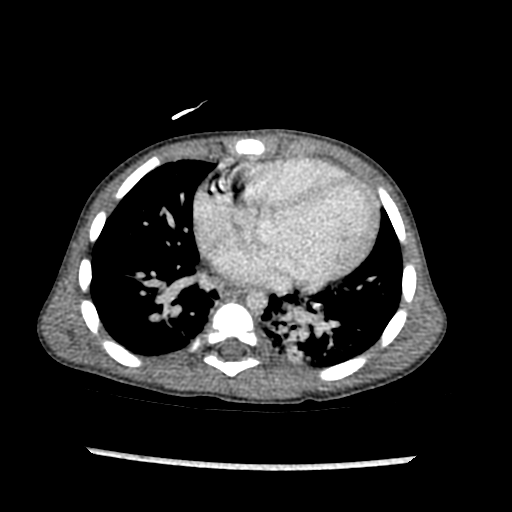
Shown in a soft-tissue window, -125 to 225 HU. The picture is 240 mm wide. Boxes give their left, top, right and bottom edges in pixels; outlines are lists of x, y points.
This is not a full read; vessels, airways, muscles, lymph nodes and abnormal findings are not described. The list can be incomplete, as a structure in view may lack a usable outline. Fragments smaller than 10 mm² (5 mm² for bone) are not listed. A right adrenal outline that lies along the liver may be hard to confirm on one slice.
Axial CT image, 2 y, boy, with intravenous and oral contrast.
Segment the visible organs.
The right lung is at outline (182, 160) (205, 162) (212, 166) (193, 191) (190, 226) (183, 225) (180, 229) (193, 236) (197, 251) (193, 271) (170, 281) (159, 277) (154, 269) (112, 273) (140, 285) (137, 295) (147, 297) (155, 308) (145, 317) (150, 324) (163, 323) (172, 329) (184, 311) (180, 295) (193, 286) (207, 297) (210, 304) (201, 328) (193, 336) (179, 330) (179, 338) (186, 340) (183, 344) (178, 345) (174, 341) (171, 347) (143, 353) (118, 340) (107, 329) (98, 312) (92, 296) (94, 247) (108, 219) (147, 174) (165, 164) with a hole (182, 188) (186, 192) (186, 201) (181, 208) (177, 192) with a hole (162, 205) (174, 215) (175, 231) (157, 216). The heart is at outline (287, 156) (316, 157) (343, 168) (370, 189) (379, 207) (377, 233) (362, 261) (333, 284) (299, 292) (266, 289) (220, 274) (201, 255) (195, 227) (200, 199) (220, 175) (246, 162). The esophagus is at left=220, top=282, right=243, bottom=299. Spinal canal at left=221, top=337, right=244, bottom=357. Left lung: outline (383, 215) (387, 217) (393, 229) (401, 257) (397, 306) (375, 340) (366, 347) (360, 348) (352, 340) (338, 344) (336, 331) (345, 324) (335, 313) (326, 312) (323, 300) (328, 294) (337, 296) (340, 291) (350, 294) (369, 290) (369, 285) (374, 283) (379, 287) (386, 279) (376, 272) (366, 275) (355, 284) (352, 283) (376, 245). Bones at left=79, top=260, right=91, bottom=289; left=81, top=301, right=98, bottom=332; left=90, top=213, right=105, bottom=239; left=104, top=342, right=138, bottom=366; outline (154, 157) (157, 158) (159, 162) (148, 170) (123, 195) (119, 196) (117, 192) (125, 180) (139, 167); outline (210, 356) (222, 362) (240, 362) (252, 359) (256, 360) (257, 363) (231, 376) (215, 366) (207, 363) (205, 359); left=208, top=303, right=256, bottom=345; left=236, top=139, right=263, bottom=154; outline (353, 359) (361, 359) (363, 360) (363, 362) (356, 370) (350, 374) (334, 380) (326, 380) (322, 377) (322, 374) (331, 367); outline (381, 190) (385, 191) (399, 212) (399, 215) (404, 226) (405, 236) (403, 239) (401, 239) (396, 233) (392, 222) (382, 203) (380, 197); left=383, top=311, right=405, bottom=345; left=402, top=266, right=416, bottom=300. The skin surface is at outline (259, 128) (292, 129) (334, 138) (363, 152) (390, 175) (411, 211) (445, 315) (443, 336) (430, 356) (410, 373) (380, 387) (342, 399) (292, 405) (248, 405) (163, 395) (73, 369) (53, 358) (38, 334) (40, 311) (82, 209) (99, 183) (122, 162) (163, 140) (196, 132).